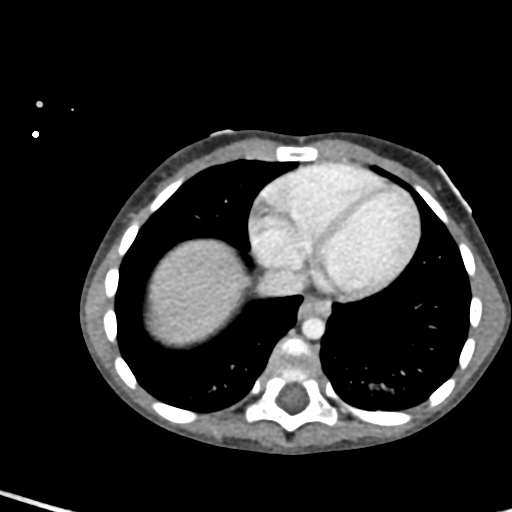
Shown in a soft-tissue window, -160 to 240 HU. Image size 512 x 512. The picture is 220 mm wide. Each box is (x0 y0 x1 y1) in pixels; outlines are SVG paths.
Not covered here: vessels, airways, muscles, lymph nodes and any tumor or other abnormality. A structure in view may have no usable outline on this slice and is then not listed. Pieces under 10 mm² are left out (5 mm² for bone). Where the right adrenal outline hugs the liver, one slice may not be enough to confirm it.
Pediatric CT, axial slice, 3 y, boy, contrast given.
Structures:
- Vertebral canal: (279 383 306 412)
- Right lung: outline M238 160L293 162L295 166L267 182L252 200L247 214L248 246L245 250L221 237L199 235L173 243L159 256L141 289L138 313L141 329L156 347L175 354L195 352L215 343L251 306L267 300L296 297L295 322L275 342L262 370L242 397L218 409L196 411L167 403L153 395L142 386L122 355L116 317L120 267L141 228L185 183L209 168Z; area 36.4 cm²
- Left lung: outline M413 193L441 221L459 251L469 283L467 333L450 375L422 401L399 409H389L381 403L373 409H366L349 403L333 387L322 366V338L335 305L360 302L386 289L414 257L422 237V217Z with a hole M362 379L383 381L393 386L396 393L394 396L375 391L371 393L360 383Z; area 32.4 cm²
- Heart: outline M319 163L347 164L378 174L406 191L419 215V239L409 261L387 285L357 299H332L274 287L261 272L252 252L248 224L259 193L284 174Z; area 34.6 cm²
- Esophagus: (302 297 329 316)
- Liver: outline M202 239L215 240L232 249L251 282L238 309L219 329L191 345H170L156 338L147 326L146 301L150 283L170 251L186 242Z; area 15.4 cm²
- Bone: (104 310 116 340); (105 269 118 296); (115 358 135 387); (119 224 137 254); outline M179 180L180 183L176 189L157 208L152 210L151 206L156 198L168 186Z; (153 403 194 423); outline M291 370L299 372L304 377L302 379L287 378L274 398V403L290 416L299 414L310 403V397L303 383L308 380H313L317 384L320 395L335 411L336 420L333 424L330 425L322 421H306L294 429L288 430L272 419L261 418L248 420L246 416L248 409L260 402L266 391L267 383L276 377L283 379L284 372Z; (250 382 258 394); (277 147 317 160); (282 339 307 354); (327 385 337 399); outline M350 408L367 412H398L407 415L409 418L401 424L381 425L361 418L354 413Z; outline M417 186L427 192L439 205L445 214V221L438 216L424 199L417 190Z; (430 380 454 405); (460 244 474 274); (460 339 474 368); (470 298 481 326)
- Body surface (skin): outline M226 130L365 134L422 154L452 181L469 207L503 280L510 288L511 324L510 335L485 371L446 413L407 436L378 445L310 454H270L217 446L171 431L133 408L107 382L88 350L80 322L82 289L92 260L125 202L162 162L180 149Z